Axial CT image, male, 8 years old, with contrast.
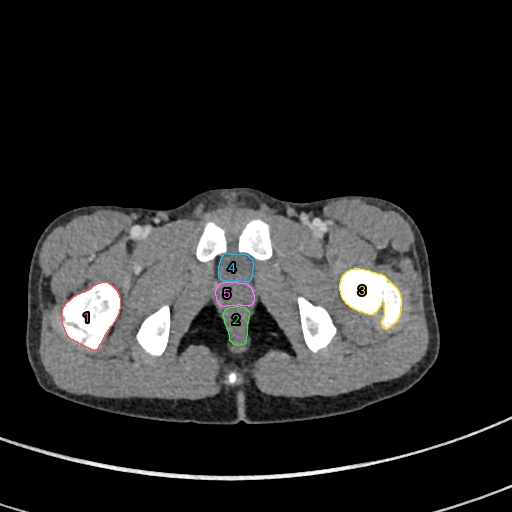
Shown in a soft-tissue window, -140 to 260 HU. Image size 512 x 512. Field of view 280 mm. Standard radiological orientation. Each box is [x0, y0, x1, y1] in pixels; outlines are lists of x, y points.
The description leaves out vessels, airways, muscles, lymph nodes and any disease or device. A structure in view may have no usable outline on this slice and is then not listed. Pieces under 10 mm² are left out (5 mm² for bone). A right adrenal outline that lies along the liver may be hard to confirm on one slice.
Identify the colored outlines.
1: right proximal femur
2: rectum
3: left proximal femur
4: urinary bladder
5: prostate
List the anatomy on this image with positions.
[{"structure": "urinary bladder", "location": ["outline 225,253 246,254 252,259 252,277 249,281 226,281 218,277 219,262 222,255"]},
{"structure": "rectum", "location": ["outline 234,306 245,307 249,311 246,341 244,344 240,345 233,344 229,340 228,331 222,315 226,308"]},
{"structure": "prostate", "location": ["outline 223,282 237,282 248,284 251,287 254,294 253,303 249,306 239,304 225,306 220,305 216,300 215,290 217,285"]},
{"structure": "right proximal femur", "location": ["outline 100,282 108,282 117,290 120,297 120,309 98,348 93,350 66,335 62,325 61,312 65,303 73,296"]},
{"structure": "left proximal femur", "location": ["outline 354,268 382,274 398,289 401,297 401,310 397,321 390,327 385,329 381,324 384,315 383,302 376,312 368,314 350,307 342,299 339,290 340,279 346,271"]},
{"structure": "other bones", "location": ["outline 165,306 169,310 169,333 167,343 161,353 158,355 153,355 143,348 138,341 137,335 144,321", "outline 209,223 213,223 223,231 225,238 225,250 216,254 206,261 202,261 197,257 196,251 204,230 207,224", "[230, 375, 234, 380]", "outline 254,220 259,220 263,222 268,228 269,239 271,243 271,254 266,259 258,259 247,252 241,251 239,248 239,241 242,232 245,227", "outline 300,298 306,300 314,306 322,308 329,316 335,328 335,332 330,341 324,347 316,351 310,349 304,339 300,318 300,310 298,305 298,300"]},
{"structure": "skin surface", "location": ["outline 220,188 251,188 294,203 338,196 368,196 390,202 406,212 419,229 429,261 430,287 439,330 439,347 429,370 404,393 358,411 273,425 149,421 91,409 49,393 36,380 26,351 30,263 48,225 59,216 86,206 161,210"]}]